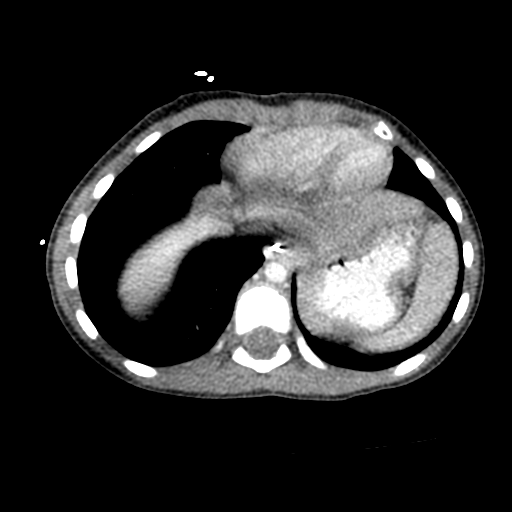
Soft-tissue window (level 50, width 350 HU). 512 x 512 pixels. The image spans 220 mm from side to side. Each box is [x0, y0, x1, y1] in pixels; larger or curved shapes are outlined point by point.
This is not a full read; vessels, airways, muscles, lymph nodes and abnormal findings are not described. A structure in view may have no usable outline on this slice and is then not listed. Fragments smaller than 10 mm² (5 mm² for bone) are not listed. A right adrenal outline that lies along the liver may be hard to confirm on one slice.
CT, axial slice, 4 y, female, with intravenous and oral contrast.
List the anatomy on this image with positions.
- Spinal canal: [244, 327, 278, 358]
- Right lung: outline 192,122 229,122 244,128 223,144 217,158 217,176 201,181 180,211 127,247 111,281 113,304 130,326 148,333 169,330 173,337 183,325 180,312 174,308 176,291 184,266 192,255 216,245 222,251 258,256 261,260 241,282 227,322 204,351 181,361 153,365 124,354 98,330 82,296 78,259 88,221 116,179 159,140; 36.9 cm²
- Left lung: [292, 283, 295, 310]; outline 460,275 459,297 442,332 417,353 386,369 358,371 325,362 309,347 296,319 296,314 302,324 314,333 349,340 363,350 381,352 399,349 421,338 436,324 454,293; outline 395,147 401,148 413,160 420,172 431,182 443,198 455,223 457,238 445,222 432,214 417,200 392,191 387,187 388,176 392,166 392,152; 10.2 cm²
- Heart: outline 263,124 337,125 369,130 390,149 389,170 375,185 326,205 305,205 267,196 232,181 221,170 226,147 242,133; 20.4 cm²
- Esophagus: [265, 236, 298, 262]; 1.4 cm²
- Liver: outline 221,184 311,211 345,207 381,187 411,196 423,207 415,216 383,221 353,241 322,253 315,252 287,226 263,219 237,223 190,245 183,252 162,293 143,311 128,311 120,294 119,282 131,256 151,239 185,220 199,191; 21.5 cm²
- Spleen: outline 437,222 449,227 457,254 455,281 443,309 424,331 408,343 389,348 371,348 367,343 369,340 377,341 377,336 391,330 407,315 416,290 426,231 429,226; 7.9 cm²
- Stomach: outline 415,218 422,218 424,224 416,273 410,283 401,287 404,308 395,323 380,331 358,333 336,329 316,332 304,322 297,289 298,268 303,262 313,256 323,257 346,248 383,224; 18.9 cm²
- Bones: [65, 257, 77, 287]; [70, 214, 86, 242]; [76, 310, 97, 338]; [93, 174, 113, 198]; [124, 361, 155, 377]; [136, 132, 159, 151]; outline 282,344 285,345 288,349 290,354 289,358 267,372 258,372 253,368 238,363 232,357 234,352 240,347 250,357 256,360 268,360 276,354; [235, 285, 289, 334]; [298, 337, 323, 367]; [374, 122, 391, 139]; [394, 354, 425, 375]; [416, 158, 434, 178]; [446, 197, 461, 221]; [453, 293, 468, 321]; [463, 241, 473, 267]
- Skin surface: outline 207,89 253,93 323,92 367,102 402,122 446,169 475,218 483,249 483,278 477,306 466,329 436,366 407,383 339,400 193,398 161,393 130,383 98,363 74,340 56,311 46,274 48,241 62,207 93,165 141,119 180,96